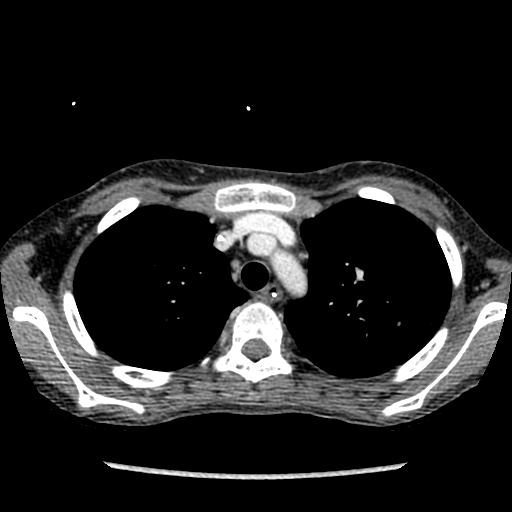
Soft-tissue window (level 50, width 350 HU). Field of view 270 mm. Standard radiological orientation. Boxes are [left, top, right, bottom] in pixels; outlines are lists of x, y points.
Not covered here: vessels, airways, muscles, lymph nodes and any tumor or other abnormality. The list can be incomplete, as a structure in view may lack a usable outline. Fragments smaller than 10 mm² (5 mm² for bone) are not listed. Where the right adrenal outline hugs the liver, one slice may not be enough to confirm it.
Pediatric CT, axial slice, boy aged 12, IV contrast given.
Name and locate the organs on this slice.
[{"structure": "right lung", "location": ["outline 151,206 191,212 205,218 213,231 211,245 227,259 233,285 247,296 229,312 213,344 194,361 175,369 139,367 107,353 86,328 74,292 76,270 84,253 111,226 133,212"], "area": "55.8 cm²"},
{"structure": "spinal canal", "location": ["[244, 339, 267, 358]"]},
{"structure": "esophagus", "location": ["[260, 283, 282, 302]"]},
{"structure": "left lung", "location": ["outline 358,198 396,206 424,224 443,253 451,291 438,327 409,358 374,375 345,377 323,369 302,352 284,320 284,314 288,306 305,298 310,291 310,253 302,238 302,225 342,202 with a hole 354,265 364,270 365,280 355,285 352,283"], "area": "60.1 cm²"},
{"structure": "bones", "location": ["outline 18,306 35,307 44,314 57,350 67,366 87,388 94,393 105,397 139,404 143,410 140,413 131,407 115,403 96,403 87,407 80,404 80,393 77,386 56,355 45,334 31,322 25,320 18,321 14,319 13,311", "outline 66,293 69,293 73,298 79,317 93,344 95,354 91,354 81,345 76,339 68,323 63,306 64,296", "outline 128,198 135,198 138,201 138,204 135,208 101,231 98,231 98,225 104,216 115,205", "[113, 366, 168, 387]", "[216, 183, 295, 211]", "outline 257,303 268,307 277,318 281,329 279,353 291,369 288,373 277,373 252,381 230,369 219,370 216,363 232,347 234,325 239,314 248,306 with a hole 252,337 261,337 272,350 268,357 255,363 240,352 244,342", "[359, 187, 393, 203]", "outline 490,302 500,302 505,305 502,318 487,323 474,334 455,364 426,393 421,405 413,409 398,411 388,415 385,414 383,410 388,406 418,394 437,378 458,354 469,337 481,310", "outline 444,329 446,330 446,337 444,342 431,361 420,371 412,376 400,381 396,380 399,369 418,353 441,330", "outline 439,228 451,237 460,257 461,277 457,284 453,280 446,256 437,237 437,230"]},
{"structure": "skin surface", "location": ["outline 154,159 291,172 374,160 405,166 435,181 511,252 510,302 491,355 478,380 464,394 433,413 387,427 354,425 300,414 254,416 229,413 126,427 85,420 57,407 43,395 28,372 1,301 1,242 56,202 120,168"]}]